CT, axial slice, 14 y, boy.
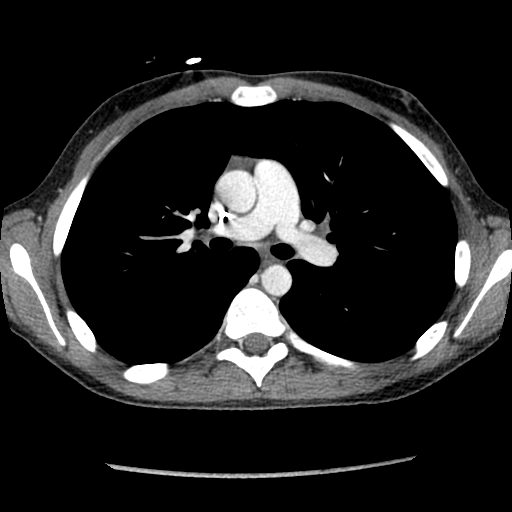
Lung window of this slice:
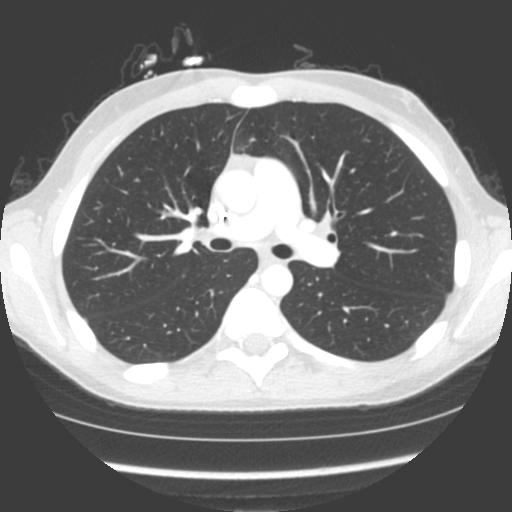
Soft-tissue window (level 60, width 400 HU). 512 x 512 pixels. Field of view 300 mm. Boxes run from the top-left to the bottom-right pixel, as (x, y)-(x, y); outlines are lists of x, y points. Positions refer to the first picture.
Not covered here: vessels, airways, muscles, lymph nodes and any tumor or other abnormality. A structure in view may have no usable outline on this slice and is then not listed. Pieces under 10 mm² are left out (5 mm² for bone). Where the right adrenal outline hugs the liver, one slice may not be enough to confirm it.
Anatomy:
- Spinal canal: (242, 332)-(269, 356)
- Right lung: outline (208, 102) (227, 102) (236, 106) (228, 122) (232, 152) (211, 189) (208, 225) (199, 227) (196, 224) (202, 212) (199, 207) (191, 207) (183, 213) (166, 205) (167, 211) (161, 215) (162, 218) (175, 216) (186, 220) (189, 226) (178, 233) (140, 233) (137, 236) (144, 242) (177, 240) (176, 254) (189, 251) (196, 241) (208, 248) (215, 238) (224, 238) (231, 243) (231, 249) (253, 249) (257, 254) (257, 268) (233, 296) (217, 330) (205, 344) (176, 361) (128, 363) (98, 342) (87, 321) (72, 304) (62, 275) (62, 251) (86, 187) (106, 157) (131, 132) (151, 118) (170, 110); 113.3 cm²
- Left lung: outline (283, 100) (336, 102) (374, 118) (417, 157) (447, 197) (456, 235) (453, 289) (436, 319) (398, 355) (380, 361) (359, 361) (336, 355) (307, 341) (280, 310) (280, 301) (294, 282) (288, 268) (290, 261) (302, 260) (318, 268) (331, 268) (340, 255) (336, 243) (328, 238) (335, 232) (332, 223) (338, 212) (332, 216) (327, 210) (319, 221) (307, 217) (302, 211) (298, 184) (287, 166) (274, 157) (254, 157) (246, 152) (246, 110) with a hole (322, 170) (335, 178) (331, 188) (323, 178) with a hole (310, 189) (316, 202) (314, 210) (309, 204) with a hole (372, 243) (397, 251) (390, 254) (379, 252) (371, 246); 119.5 cm²
- Esophagus: (263, 253)-(275, 265)
- Bones: outline (16, 243) (23, 247) (27, 252) (30, 259) (30, 266) (34, 279) (49, 308) (54, 325) (64, 341) (62, 345) (58, 341) (48, 322) (43, 306) (36, 292) (30, 283) (25, 278) (16, 273) (13, 269) (10, 259) (10, 248) (13, 244); outline (83, 180) (85, 181) (83, 190) (77, 207) (73, 214) (67, 235) (61, 249) (56, 253) (53, 248) (53, 237) (56, 224) (68, 198); outline (69, 312) (73, 312) (83, 320) (91, 331) (94, 338) (94, 349) (92, 351) (86, 349) (79, 342) (74, 334) (68, 320); (125, 363)-(165, 383); outline (278, 343) (284, 344) (287, 349) (287, 352) (281, 359) (279, 359) (272, 365) (261, 379) (261, 385) (259, 386) (256, 384) (252, 376) (243, 368) (228, 359) (220, 359) (218, 357) (218, 354) (220, 352) (231, 348) (238, 349) (249, 358) (254, 356) (264, 357) (267, 355) (270, 348); (225, 288)-(285, 339); (232, 86)-(275, 105); outline (291, 333) (303, 342) (323, 352) (340, 358) (348, 363) (344, 365) (341, 363) (331, 362) (317, 355) (301, 350) (296, 347) (292, 342) (290, 338); outline (394, 125) (401, 128) (418, 140) (435, 158) (441, 166) (447, 179) (447, 181) (444, 184) (441, 183) (435, 177) (411, 147) (397, 133) (393, 127); outline (442, 322) (446, 325) (440, 339) (425, 354) (419, 357) (414, 357) (418, 351) (417, 341) (419, 338) (433, 325); (455, 242)-(470, 285); outline (506, 250) (510, 250) (511, 255) (509, 272) (506, 276) (495, 282) (486, 291) (478, 302) (466, 324) (461, 331) (457, 335) (455, 335) (457, 329) (461, 325) (484, 286) (493, 265) (498, 257)
- Skin surface: outline (191, 65) (248, 74) (298, 70) (346, 72) (396, 86) (418, 99) (450, 136) (480, 185) (510, 215) (510, 299) (494, 341) (435, 383) (393, 401) (289, 409) (206, 410) (142, 407) (103, 397) (62, 372) (22, 339) (12, 328) (1, 299) (1, 214) (43, 179) (75, 131) (105, 100) (134, 84)